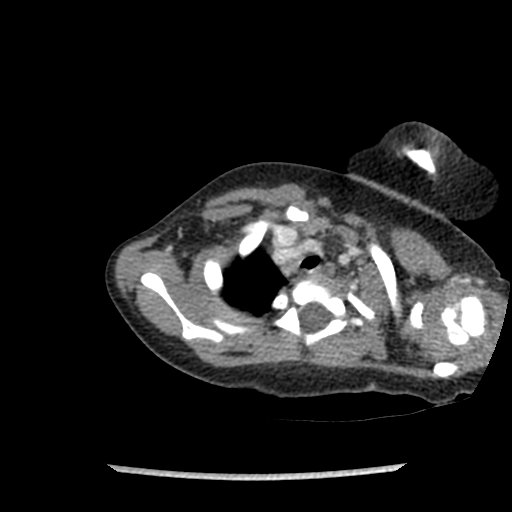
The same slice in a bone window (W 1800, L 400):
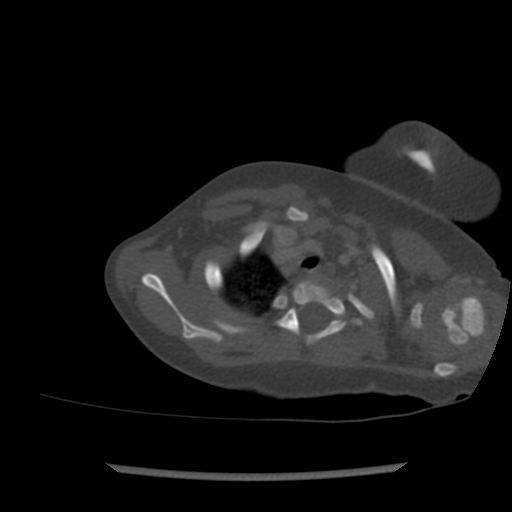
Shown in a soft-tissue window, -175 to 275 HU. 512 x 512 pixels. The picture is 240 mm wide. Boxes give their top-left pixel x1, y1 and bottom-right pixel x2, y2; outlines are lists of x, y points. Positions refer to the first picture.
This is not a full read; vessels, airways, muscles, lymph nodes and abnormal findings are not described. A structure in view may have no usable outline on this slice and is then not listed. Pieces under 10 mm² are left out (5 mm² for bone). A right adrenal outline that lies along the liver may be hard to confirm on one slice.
Axial CT image, boy, 2 years old, with intravenous contrast.
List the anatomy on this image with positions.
Right lung: x1=224 y1=252 x2=283 y2=313
Spinal canal: x1=299 y1=304 x2=327 y2=328
Esophagus: x1=309 y1=262 x2=335 y2=276
Bones: outline [148, 272, 154, 273, 160, 278, 170, 299, 178, 311, 187, 320, 194, 325, 217, 332, 222, 336, 221, 340, 218, 342, 205, 337, 193, 337, 189, 339, 184, 337, 182, 334, 182, 322, 174, 309, 156, 291, 145, 286, 142, 283, 142, 276]; x1=204 y1=262 x2=221 y2=289; x1=218 y1=323 x2=239 y2=333; x1=238 y1=226 x2=264 y2=254; x1=274 y1=294 x2=287 y2=308; x1=276 y1=308 x2=299 y2=333; x1=288 y1=208 x2=307 y2=219; outline [302, 281, 310, 281, 317, 286, 321, 286, 326, 290, 331, 298, 339, 298, 344, 306, 343, 313, 336, 315, 322, 303, 316, 300, 308, 301, 302, 305, 297, 303, 294, 300, 292, 293, 297, 285]; x1=306 y1=319 x2=346 y2=343; x1=348 y1=293 x2=373 y2=319; x1=352 y1=319 x2=361 y2=325; outline [374, 247, 380, 249, 388, 257, 393, 266, 395, 281, 394, 302, 388, 294, 381, 274, 372, 257, 371, 252]; x1=408 y1=150 x2=433 y2=172; x1=410 y1=302 x2=423 y2=327; x1=434 y1=362 x2=456 y2=376; x1=442 y1=296 x2=484 y2=344
Skin surface: outline [409, 122, 425, 124, 446, 135, 489, 169, 498, 186, 495, 204, 472, 226, 472, 234, 510, 283, 510, 302, 490, 357, 467, 392, 447, 403, 430, 403, 381, 393, 279, 397, 219, 386, 184, 373, 162, 360, 126, 323, 106, 284, 108, 262, 126, 240, 229, 170, 269, 161, 334, 168, 392, 128]